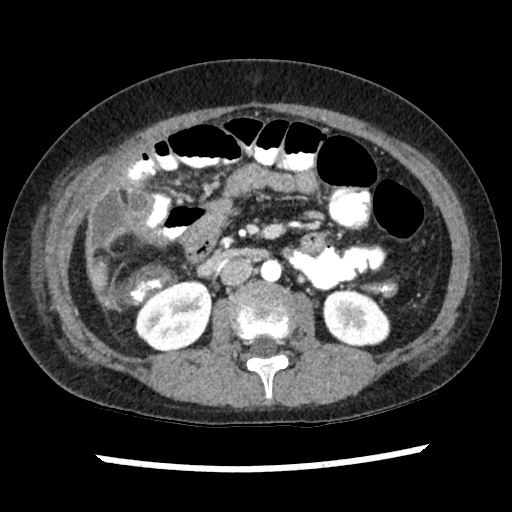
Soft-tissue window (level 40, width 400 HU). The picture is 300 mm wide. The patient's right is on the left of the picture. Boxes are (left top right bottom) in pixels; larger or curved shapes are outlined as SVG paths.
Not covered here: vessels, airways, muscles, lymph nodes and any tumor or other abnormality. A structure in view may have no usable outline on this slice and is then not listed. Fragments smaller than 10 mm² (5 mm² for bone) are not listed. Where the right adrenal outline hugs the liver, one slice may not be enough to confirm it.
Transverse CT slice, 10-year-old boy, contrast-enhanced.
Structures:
[{"structure": "spinal canal", "location": ["outline M260 334L272 336L277 343V349L275 353L266 358L258 357L254 355L251 351L252 341Z"]},
{"structure": "liver", "location": ["outline M94 256H99L103 258L106 263V284L105 287L99 292H97L94 289L91 281V261Z"], "area": "1.8 cm²"},
{"structure": "duodenum", "location": ["outline M235 247L265 248L269 250L272 253V255L269 258H265L259 261H254L248 257H235L222 263L207 278H202L197 275V268L209 256L218 251Z"], "area": "3.5 cm²"},
{"structure": "small intestine", "location": ["outline M231 114L301 118L330 133L340 132L362 141L379 167V176L369 195L370 214L366 226L362 230H353L334 222L328 214L331 189L319 183L308 195L263 188L237 197L235 216L208 254L197 263H190L185 258L179 242L156 249L138 238L127 222L126 190L116 178L121 165L142 147L165 134Z", "outline M313 231L321 232L324 235V240L321 249L316 254L305 251L300 245V238L304 234Z"], "area": "82.2 cm²"},
{"structure": "large intestine", "location": ["outline M158 258L165 261L175 271L178 280L157 290L135 308H126L119 305L113 297L114 286L128 274Z", "outline M326 242L340 250L354 243H378L387 252V259L379 269L371 273L322 291L315 288L299 269L286 260L281 255V251L286 246H292L299 248L306 254L317 256Z", "outline M392 274L396 275L399 278V288L397 293L393 297L383 298L362 291L358 287L360 284L365 282H379L385 280Z", "outline M383 176H389L408 186L425 204L426 217L422 227L412 238L405 242H398L388 237L373 219L371 194L375 184Z"], "area": "29.1 cm²"},
{"structure": "right kidney", "location": ["outline M187 280L199 281L209 293L211 307L205 328L200 336L188 345L170 350L156 349L137 333L135 326L137 315L145 302L154 294Z"], "area": "13.8 cm²"},
{"structure": "left kidney", "location": ["outline M336 290L360 292L374 300L389 322V335L380 343L362 346L349 345L334 337L326 326L323 305L326 298Z"], "area": "10.2 cm²"},
{"structure": "bones", "location": ["outline M245 307H248L252 310L253 318L255 320H265L271 315L277 322H279L285 316L287 318L286 333L281 337H274L268 333H257L252 338L249 339L242 337L240 334H242L243 332L237 319L239 317L240 311L243 310Z", "outline M278 355H284L287 358L288 363L284 368L278 369L273 374L271 396L267 397L262 378L256 371L248 369L247 362L249 359L254 357L267 359Z"]},
{"structure": "skin surface", "location": ["outline M233 58H270L318 64L383 86L432 119L475 171L491 204L499 233V302L488 334L475 355L453 379L433 394L388 411L337 423L266 427L184 425L105 409L72 395L43 371L22 343L1 292V240L16 199L37 163L72 123L116 92L168 70Z"]}]